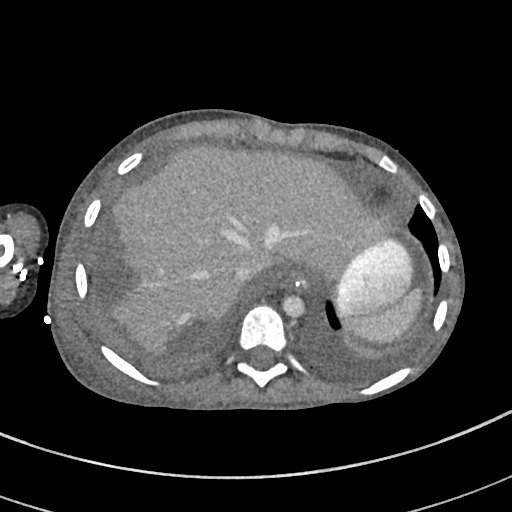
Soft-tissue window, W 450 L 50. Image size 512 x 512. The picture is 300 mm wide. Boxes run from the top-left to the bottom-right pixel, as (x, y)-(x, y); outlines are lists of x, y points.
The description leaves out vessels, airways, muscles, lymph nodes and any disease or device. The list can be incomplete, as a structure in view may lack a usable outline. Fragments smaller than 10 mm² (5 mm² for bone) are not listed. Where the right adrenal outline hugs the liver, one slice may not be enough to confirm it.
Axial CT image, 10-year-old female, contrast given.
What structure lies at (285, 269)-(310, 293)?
Esophagus.
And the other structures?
Spinal canal: (250, 345)-(274, 369)
Left lung: outline (418, 207) (429, 219) (437, 239) (437, 278) (435, 277) (434, 268) (432, 266) (432, 262) (430, 260) (430, 257) (424, 244) (410, 230) (410, 221)
Heart: (357, 183)-(375, 199); (374, 201)-(391, 219)
Liver: outline (198, 145) (287, 153) (330, 166) (343, 175) (388, 234) (358, 248) (346, 262) (334, 286) (326, 283) (320, 269) (305, 263) (283, 261) (264, 267) (250, 278) (225, 315) (214, 321) (194, 320) (170, 341) (164, 355) (155, 356) (139, 347) (109, 313) (110, 308) (138, 282) (126, 260) (113, 210) (126, 190) (153, 177) (169, 156)
Spleen: outline (415, 287) (423, 290) (424, 305) (413, 326) (397, 341) (387, 343) (370, 341) (355, 335) (343, 326) (341, 321) (346, 317) (369, 317) (389, 310) (397, 305)
Stomach: outline (393, 235) (406, 246) (411, 255) (414, 271) (408, 290) (396, 304) (378, 313) (340, 316) (336, 305) (337, 289) (349, 260) (364, 246)
Bones: (75, 264)-(87, 297); (84, 200)-(100, 226); outline (102, 347) (106, 347) (111, 350) (130, 364) (145, 378) (156, 383) (150, 384) (140, 381) (117, 368) (104, 355); (118, 153)-(141, 173); (226, 355)-(234, 363); outline (240, 363) (244, 363) (255, 370) (262, 372) (267, 371) (279, 363) (283, 364) (286, 367) (286, 369) (284, 372) (275, 375) (269, 379) (264, 385) (260, 386) (251, 376) (238, 369) (237, 367); (240, 306)-(285, 350); (291, 358)-(305, 372); outline (407, 368) (409, 369) (408, 373) (404, 378) (397, 383) (371, 394) (362, 392) (363, 390) (369, 388) (375, 383) (393, 373); (380, 156)-(395, 171); (420, 195)-(434, 218); (434, 301)-(446, 329); (438, 245)-(450, 271)
Skin surface: outline (207, 108) (236, 110) (280, 122) (352, 128) (394, 148) (421, 175) (443, 209) (457, 239) (463, 263) (464, 289) (459, 315) (449, 338) (438, 356) (418, 377) (370, 401) (307, 409) (146, 407) (100, 395) (69, 371) (54, 343) (41, 295) (21, 311) (1, 318) (1, 205) (28, 205) (53, 226) (61, 219) (88, 173) (127, 135) (162, 116)